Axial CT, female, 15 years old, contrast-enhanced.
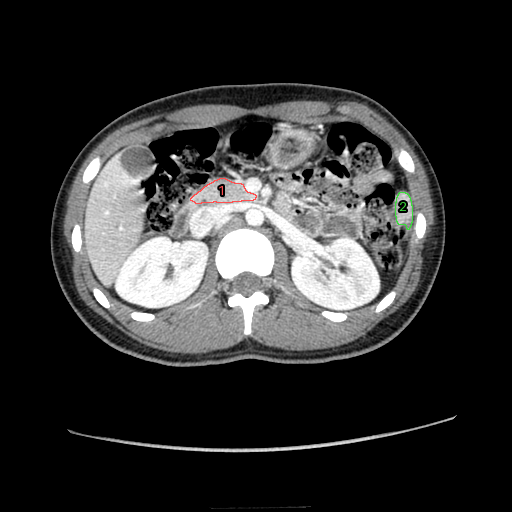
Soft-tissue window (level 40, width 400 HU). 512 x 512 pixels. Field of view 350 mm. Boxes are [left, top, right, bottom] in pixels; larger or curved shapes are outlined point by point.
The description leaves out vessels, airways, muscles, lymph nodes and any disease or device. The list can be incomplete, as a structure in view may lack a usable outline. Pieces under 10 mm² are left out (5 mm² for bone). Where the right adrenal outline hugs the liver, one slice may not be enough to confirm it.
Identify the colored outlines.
1: pancreas
2: spleen
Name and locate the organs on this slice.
- Liver: outline 115,154 118,155 118,165 122,172 137,181 142,197 143,219 135,245 120,264 111,283 106,285 96,276 88,259 84,222 94,183
- Right kidney: outline 159,236 168,238 172,243 189,240 207,245 207,260 197,287 181,301 160,307 146,307 125,300 115,289 116,277 122,264 135,249
- Gallbladder: [119, 145, 155, 178]
- Large bowel: outline 195,126 214,126 219,131 213,172 180,206 167,231 145,234 144,198 139,182 151,176 157,166 156,156 148,143 175,130; [226, 120, 273, 160]; outline 343,119 360,122 387,140 394,150 393,159 377,171 367,174 358,173 347,166 324,140 324,134 328,127 332,123; outline 383,181 390,182 395,189 393,220 397,226 403,226 405,231 404,237 400,241 401,262 398,267 392,269 381,267 371,251 364,245 364,197 376,184
- Duodenum: outline 189,203 192,204 192,207 185,233 181,237 171,236 170,229 176,217 182,208
- Pancreas: [190, 178, 256, 203]
- Vertebral canal: [234, 271, 259, 294]
- Stomach: [268, 130, 315, 169]
- Small bowel: outline 326,156 337,159 355,175 366,176 386,170 393,177 393,181 376,182 363,195 360,212 362,228 356,239 345,235 310,235 272,206 272,199 280,189 269,179 269,174 313,167
- Left kidney: outline 337,238 348,238 356,242 368,255 379,276 379,288 370,301 343,310 330,309 313,302 298,289 291,276 291,263 295,256 312,258 323,273 334,268 346,274 347,267 340,263 330,250 330,244
- Spleen: [395, 192, 412, 229]
- Bone: [71, 225, 82, 251]; [83, 158, 99, 182]; [93, 288, 110, 307]; [131, 312, 154, 322]; [215, 228, 274, 278]; outline 256,291 260,291 264,294 268,298 268,302 266,304 258,304 254,308 252,315 251,331 248,334 246,334 244,333 244,320 242,309 239,306 230,306 228,304 228,299 237,293 241,294 244,297 249,297; [322, 311, 346, 322]; [376, 292, 395, 312]; [398, 150, 414, 172]; [415, 213, 426, 238]
- Body surface (skin): outline 272,82 331,86 363,94 389,111 424,152 441,192 445,239 437,273 421,307 411,321 383,345 360,355 321,363 238,359 182,367 148,361 112,347 94,334 76,314 60,287 52,261 52,215 60,187 72,163 105,126 138,106 197,88